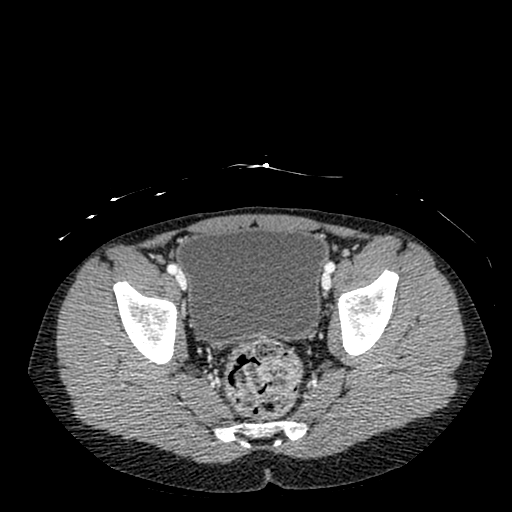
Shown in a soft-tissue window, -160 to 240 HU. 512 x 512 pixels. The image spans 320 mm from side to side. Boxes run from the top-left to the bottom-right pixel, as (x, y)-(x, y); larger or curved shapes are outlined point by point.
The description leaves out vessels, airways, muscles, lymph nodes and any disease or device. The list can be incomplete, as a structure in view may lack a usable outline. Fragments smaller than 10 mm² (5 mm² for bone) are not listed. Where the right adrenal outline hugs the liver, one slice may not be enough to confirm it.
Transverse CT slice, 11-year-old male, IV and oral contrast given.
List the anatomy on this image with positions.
The bladder is at outline (254, 228) (302, 231) (324, 238) (328, 255) (318, 275) (317, 326) (311, 335) (300, 339) (261, 334) (217, 347) (200, 338) (192, 325) (189, 283) (178, 259) (178, 248) (194, 236); area 56.7 cm². The rectum is at outline (264, 337) (279, 340) (294, 349) (302, 365) (301, 380) (295, 400) (286, 413) (270, 419) (251, 419) (240, 415) (229, 405) (224, 390) (224, 373) (235, 345); area 20.9 cm². The bone is at outline (123, 281) (146, 297) (165, 299) (175, 306) (176, 328) (173, 353) (165, 363) (159, 364) (151, 361) (133, 344) (128, 336) (113, 289) (116, 283); outline (283, 421) (302, 424) (306, 428) (305, 432) (301, 437) (294, 440) (290, 439) (282, 429) (276, 433) (254, 436) (247, 434) (239, 435) (235, 432) (233, 434) (235, 438) (226, 442) (220, 439) (216, 435) (215, 431) (217, 429) (230, 428) (232, 426) (237, 425) (260, 423) (265, 424); outline (385, 270) (394, 272) (398, 276) (392, 311) (383, 331) (373, 345) (363, 353) (353, 356) (343, 346) (338, 300) (346, 292) (369, 285). Body surface (skin): outline (248, 206) (307, 208) (396, 226) (442, 258) (468, 292) (488, 339) (487, 362) (475, 386) (448, 423) (401, 465) (364, 481) (323, 489) (287, 490) (270, 486) (245, 493) (206, 493) (167, 487) (120, 471) (99, 457) (64, 424) (35, 384) (30, 373) (30, 356) (46, 308) (60, 284) (87, 256) (112, 238) (143, 226) (189, 214).